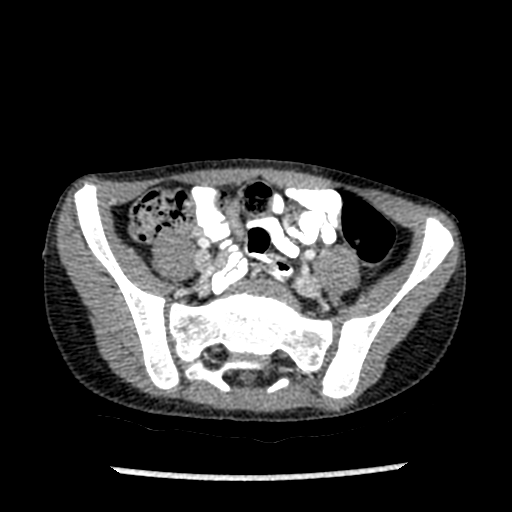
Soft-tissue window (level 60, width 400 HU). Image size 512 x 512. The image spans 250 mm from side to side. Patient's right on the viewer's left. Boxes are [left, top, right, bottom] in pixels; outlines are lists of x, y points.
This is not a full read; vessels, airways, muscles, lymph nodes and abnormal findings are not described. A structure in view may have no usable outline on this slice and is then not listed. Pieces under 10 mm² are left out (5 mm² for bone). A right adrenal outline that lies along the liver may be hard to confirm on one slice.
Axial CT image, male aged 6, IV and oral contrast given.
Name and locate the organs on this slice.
Large intestine: outline 166,182 177,183 190,190 193,200 191,220 182,230 160,241 140,243 132,237 130,232 128,209 134,199 148,187; [231, 177, 277, 217]; outline 343,190 353,192 367,200 395,225 397,230 396,244 391,253 380,263 374,265 362,263 344,240 340,227 342,204 340,192. Small intestine at outline 198,186 224,187 233,209 244,221 270,216 282,189 331,188 339,196 336,239 331,245 305,247 296,260 293,275 287,279 256,270 216,295 212,277 225,263 218,247 199,225 192,193 192,189. The skeleton is at outline 87,183 96,188 102,229 123,274 142,291 164,299 163,324 166,342 178,375 177,383 169,389 158,387 151,379 123,294 112,275 93,253 83,234 74,196; outline 242,294 282,301 302,317 331,324 331,342 320,366 316,370 305,371 280,348 268,354 233,352 221,342 205,346 191,361 183,360 176,351 177,342 170,331 172,305 182,303 198,308; outline 236,361 245,361 252,364 256,363 258,364 258,366 245,368 229,367 223,369 221,371 221,379 229,387 229,389 226,391 220,389 206,379 190,378 186,374 186,370 190,366 198,362 205,370 210,372 216,372 221,370 227,363; [268, 378, 288, 392]; outline 431,217 450,233 452,246 427,277 410,289 391,309 368,348 352,393 340,398 324,394 322,382 338,350 344,323 354,317 378,313 395,297 414,268 422,248 426,221. Outer skin contour: outline 225,158 288,160 333,168 428,198 454,217 466,250 465,300 451,344 424,378 387,401 349,415 306,422 254,423 143,413 98,397 74,377 50,333 41,292 44,241 50,217 62,193 75,180 88,174.